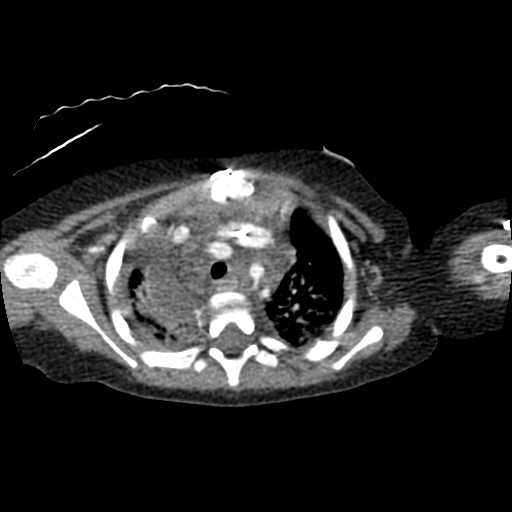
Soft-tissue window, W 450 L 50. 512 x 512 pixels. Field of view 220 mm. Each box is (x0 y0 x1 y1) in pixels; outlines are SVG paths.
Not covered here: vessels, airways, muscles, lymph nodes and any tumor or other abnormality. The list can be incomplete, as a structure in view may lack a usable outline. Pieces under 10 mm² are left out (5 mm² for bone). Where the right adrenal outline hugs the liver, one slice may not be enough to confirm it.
Pediatric CT, axial slice, girl, younger than 2 years, IV and oral contrast given.
Outlined structures:
Spinal canal at (216 326 245 352). Right lung at (126 270 141 295). Left lung: outline M298 209H304L309 214L335 248L342 267L343 291L339 309L330 323L319 333L302 337L294 345L280 335L267 308L295 260L289 229L292 216Z. Thymus at (183 195 279 221). Esophagus: (212 275 237 291). Skeleton at (4 253 57 288); outline M74 280L78 282L81 294L85 300L86 305L94 321L104 334L123 353L136 363L134 367L131 366L104 339L97 330L87 322L70 313L60 304L59 297L66 287Z; (106 240 127 291); (112 310 135 344); (141 216 155 231); (141 348 198 368); outline M251 345H255L259 352L263 351L270 355H273L276 359V363L275 365L265 364L257 360L254 354L250 355L242 364L239 370L237 383L235 385H231L228 382V375L226 370L210 354L209 351L211 348H216L222 353L226 359L238 360L243 356L244 351Z; (210 177 253 200); outline M235 309H244L247 311L253 323V330L248 334L244 332L235 322L229 321L215 337H212L210 335L211 322L224 311H230Z; (211 292 243 308); (262 338 285 350); (306 340 338 360); (329 217 351 268); (333 299 353 336); outline M375 326L381 329V337L377 341L372 342L356 351L338 369L334 368L333 365L358 344L364 336Z; (482 244 511 272). Outer skin contour: outline M294 146L323 149L345 158L401 213L411 230L420 237L431 234L445 222L478 204L492 202L509 210L510 304L498 324L481 335L446 341L417 364L364 385L326 395L250 406L161 401L96 383L61 382L43 374L24 358L1 305L0 240L3 220L58 186L119 162L154 156H218Z.